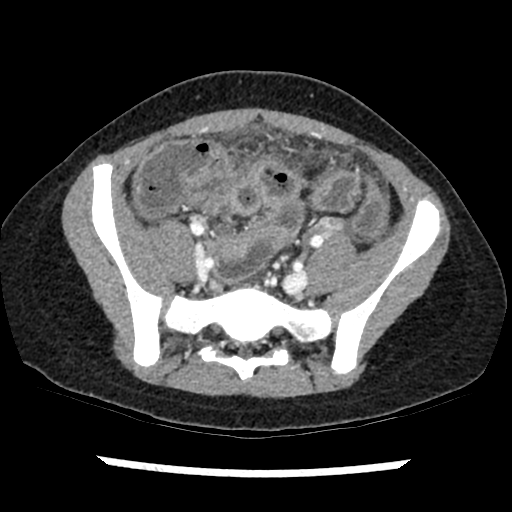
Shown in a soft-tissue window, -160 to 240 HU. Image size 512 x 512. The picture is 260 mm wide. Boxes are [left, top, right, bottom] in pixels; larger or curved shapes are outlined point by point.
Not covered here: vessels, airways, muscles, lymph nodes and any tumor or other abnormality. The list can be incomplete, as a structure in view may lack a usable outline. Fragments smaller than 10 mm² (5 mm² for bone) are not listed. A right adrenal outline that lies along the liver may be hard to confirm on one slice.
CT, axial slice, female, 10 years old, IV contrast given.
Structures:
[{"structure": "small intestine", "location": ["outline 262,156 285,161 305,177 306,181 299,190 305,204 303,222 294,239 274,253 263,270 238,282 223,281 212,274 216,265 214,258 206,253 206,240 217,236 216,228 233,234 249,229 264,217 266,207 253,215 213,215 191,208 188,202 225,173 230,157 236,166 240,166"], "area": "23.3 cm²"},
{"structure": "large intestine", "location": ["outline 194,137 211,138 221,144 227,153 225,169 214,181 189,197 175,213 158,221 140,218 132,208 130,197 131,179 136,168 159,144", "[309, 170, 362, 213]", "outline 369,174 377,182 387,200 387,222 385,229 380,236 372,240 360,240 354,238 350,234 348,226 351,217 364,203 368,187 367,176"], "area": "23.6 cm²"},
{"structure": "bones", "location": ["outline 104,163 112,167 110,176 112,210 123,258 138,285 146,292 161,298 157,321 159,355 156,361 148,366 140,365 134,360 134,329 126,285 118,265 97,234 92,221 93,168", "outline 248,288 263,292 298,310 325,311 331,322 329,332 322,337 303,341 286,327 275,325 257,339 241,341 232,337 217,322 208,323 194,333 167,324 165,315 175,296 201,301", "outline 209,346 215,352 215,356 220,358 230,358 233,356 240,357 244,360 247,360 252,357 270,358 275,351 285,350 287,353 288,360 283,365 269,364 256,366 253,369 250,377 242,379 231,366 220,363 218,361 205,361 199,352 203,348", "outline 422,200 430,202 438,211 439,230 429,247 397,273 382,292 363,327 355,366 345,373 338,373 331,365 336,348 339,319 343,313 365,301 391,272 406,242 416,207"]},
{"structure": "skin surface", "location": ["outline 227,70 289,72 336,86 386,120 445,176 489,245 507,293 495,343 485,366 472,382 432,401 374,419 310,429 227,431 161,421 68,391 49,381 26,362 1,300 1,220 36,182 77,146 131,107 184,80"]}]